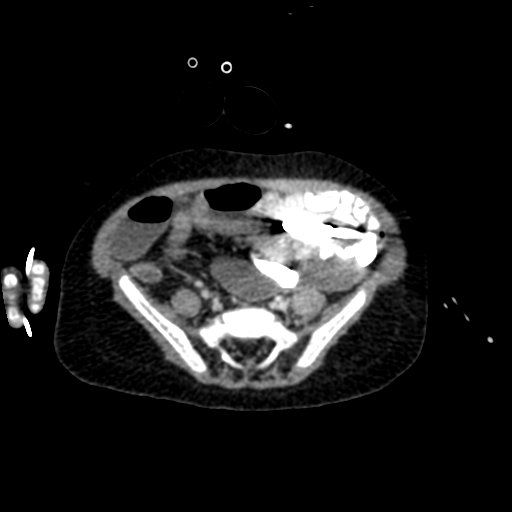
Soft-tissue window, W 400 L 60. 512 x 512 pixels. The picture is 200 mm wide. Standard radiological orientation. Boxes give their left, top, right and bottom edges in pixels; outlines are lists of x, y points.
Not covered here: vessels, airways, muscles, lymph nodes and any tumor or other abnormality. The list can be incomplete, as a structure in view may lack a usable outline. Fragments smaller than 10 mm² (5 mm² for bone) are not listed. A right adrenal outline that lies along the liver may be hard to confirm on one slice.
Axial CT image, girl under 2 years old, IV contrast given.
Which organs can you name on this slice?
Large intestine and small intestine.
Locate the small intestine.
At left=130, top=260, right=163, bottom=284; outline (266, 188) (278, 193) (345, 190) (357, 195) (373, 210) (381, 224) (385, 236) (383, 249) (365, 269) (359, 269) (349, 259) (339, 257) (311, 263) (300, 270) (305, 284) (290, 294) (281, 293) (278, 285) (258, 270) (246, 252) (233, 250) (226, 235) (193, 233) (183, 261) (179, 263) (162, 255) (166, 235) (182, 209) (188, 209) (203, 222) (226, 222) (255, 209); 19.8 cm².
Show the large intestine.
Outline (151, 195) (168, 195) (179, 201) (179, 206) (171, 222) (142, 255) (130, 260) (114, 258) (107, 249) (108, 238) (114, 226) (131, 206); left=193, top=180, right=263, bottom=220; left=210, top=255, right=277, bottom=301; left=302, top=259, right=367, bottom=291; 13.2 cm².
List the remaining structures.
- Bones: left=4, top=275, right=16, bottom=285; left=32, top=265, right=42, bottom=272; left=34, top=278, right=43, bottom=299; outline (123, 276) (127, 276) (145, 300) (154, 309) (183, 332) (191, 348) (205, 366) (203, 371) (196, 371) (193, 369) (163, 334) (135, 306) (120, 286) (119, 281); outline (245, 308) (263, 309) (271, 313) (276, 322) (279, 322) (285, 329) (296, 336) (296, 339) (289, 346) (281, 349) (271, 361) (264, 365) (262, 364) (277, 345) (276, 340) (267, 335) (240, 337) (225, 333) (217, 339) (215, 345) (211, 346) (200, 334) (203, 328) (211, 326) (216, 319) (223, 323) (223, 314); left=222, top=352, right=235, bottom=365; outline (361, 290) (363, 290) (365, 293) (365, 299) (363, 304) (336, 331) (309, 365) (304, 367) (299, 366) (297, 364) (310, 344) (314, 332) (339, 313)
- Skin surface: outline (194, 147) (257, 152) (325, 152) (364, 169) (396, 195) (419, 231) (429, 274) (428, 318) (423, 345) (416, 359) (399, 377) (370, 394) (317, 407) (273, 411) (197, 407) (113, 391) (79, 379) (60, 361) (47, 317) (40, 315) (20, 320) (1, 307) (1, 301) (4, 301) (1, 270) (28, 262) (56, 262) (86, 219) (133, 175) (162, 156)